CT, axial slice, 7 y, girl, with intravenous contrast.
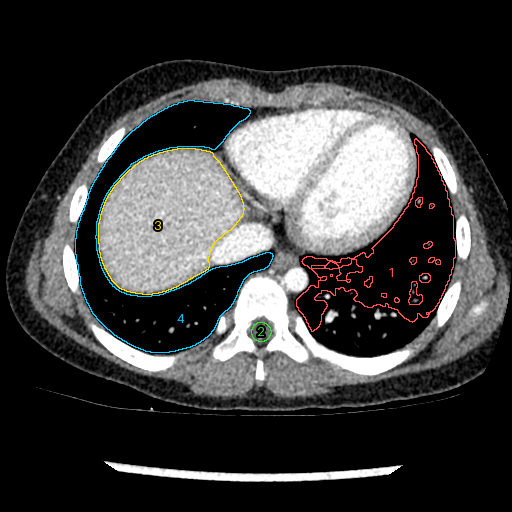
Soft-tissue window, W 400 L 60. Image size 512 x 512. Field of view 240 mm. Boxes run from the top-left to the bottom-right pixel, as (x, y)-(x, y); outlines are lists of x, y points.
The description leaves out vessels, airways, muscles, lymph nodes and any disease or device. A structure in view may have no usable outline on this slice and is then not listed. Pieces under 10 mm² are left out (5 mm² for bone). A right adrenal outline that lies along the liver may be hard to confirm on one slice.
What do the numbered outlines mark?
1: left lung
2: spinal canal
3: liver
4: right lung
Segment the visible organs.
- Spinal canal: (251, 322)-(271, 341)
- Right lung: outline (187, 100) (231, 104) (248, 108) (250, 113) (215, 149) (178, 146) (159, 150) (132, 163) (119, 177) (106, 194) (96, 222) (96, 249) (105, 275) (122, 292) (150, 296) (187, 284) (215, 267) (241, 262) (265, 252) (273, 256) (267, 267) (250, 273) (243, 280) (233, 303) (219, 317) (207, 337) (195, 345) (175, 351) (150, 352) (114, 335) (92, 313) (80, 285) (75, 254) (76, 230) (90, 188) (119, 143) (150, 116); about 36.0 cm² on this slice
- Left lung: outline (415, 138) (431, 155) (441, 175) (453, 215) (455, 257) (439, 302) (427, 317) (418, 313) (412, 322) (386, 303) (385, 306) (367, 307) (355, 301) (353, 298) (357, 294) (353, 289) (336, 288) (335, 295) (322, 290) (314, 298) (324, 300) (327, 306) (319, 326) (311, 331) (296, 306) (296, 299) (310, 285) (317, 287) (320, 278) (302, 263) (302, 259) (312, 256) (339, 262) (341, 258) (353, 258) (362, 252) (367, 257) (373, 252) (371, 248) (393, 226) (412, 197) (418, 176) with a hole (352, 259) (362, 270) (349, 272) (345, 280) (338, 280) (339, 268) (350, 264) with a hole (413, 281) (417, 284) (416, 294) (422, 296) (418, 304) (408, 301); about 25.4 cm² on this slice
- Heart: outline (314, 108) (352, 109) (389, 120) (407, 133) (415, 155) (413, 184) (400, 211) (371, 242) (343, 253) (312, 253) (278, 244) (274, 231) (250, 216) (244, 197) (222, 158) (225, 141) (243, 122) (263, 114); about 48.4 cm² on this slice
- Esophagus: (271, 252)-(293, 269)
- Liver: outline (177, 148) (212, 152) (239, 192) (243, 214) (214, 243) (208, 257) (209, 267) (205, 271) (166, 291) (152, 294) (126, 291) (111, 280) (100, 257) (98, 223) (104, 202) (114, 185) (139, 161); about 34.3 cm² on this slice
- Skeleton: outline (67, 245) (73, 253) (77, 268) (78, 281) (77, 287) (74, 291) (67, 284) (63, 271) (63, 250); (69, 185)-(87, 221); outline (92, 325) (102, 329) (124, 344) (144, 354) (157, 357) (173, 357) (174, 360) (169, 367) (157, 371) (150, 371) (146, 369) (145, 370) (135, 366) (112, 353) (97, 338) (92, 329); (98, 128)-(124, 161); outline (257, 277) (269, 278) (283, 290) (287, 301) (285, 312) (288, 317) (287, 329) (306, 350) (305, 360) (300, 362) (281, 350) (270, 351) (266, 348) (276, 331) (273, 322) (264, 315) (253, 319) (246, 329) (246, 334) (254, 345) (252, 351) (238, 351) (223, 361) (214, 357) (215, 348) (229, 336) (235, 327) (234, 313) (242, 289) (250, 279); (218, 317)-(225, 332); (256, 360)-(264, 380); outline (298, 317) (302, 320) (307, 331) (318, 345) (337, 354) (356, 358) (372, 358) (404, 350) (408, 350) (410, 352) (401, 362) (385, 371) (373, 375) (358, 374) (332, 363) (327, 359) (314, 355) (295, 329) (296, 319); outline (434, 148) (438, 148) (445, 155) (452, 167) (456, 177) (455, 192) (452, 192) (450, 190) (440, 171) (434, 156); outline (457, 282) (459, 282) (460, 285) (460, 292) (456, 305) (450, 316) (443, 324) (438, 325) (438, 308) (447, 291); outline (461, 216) (463, 216) (467, 220) (470, 229) (470, 249) (465, 258) (459, 255) (456, 240) (456, 226); (474, 307)-(482, 313)
- Outer skin contour: outline (173, 60) (204, 60) (262, 70) (343, 64) (380, 68) (416, 83) (450, 112) (478, 151) (510, 210) (510, 303) (491, 353) (475, 377) (442, 393) (364, 407) (293, 411) (197, 409) (151, 398) (78, 369) (50, 353) (24, 330) (8, 300) (3, 274) (14, 234) (31, 196) (73, 131) (103, 96) (130, 75)